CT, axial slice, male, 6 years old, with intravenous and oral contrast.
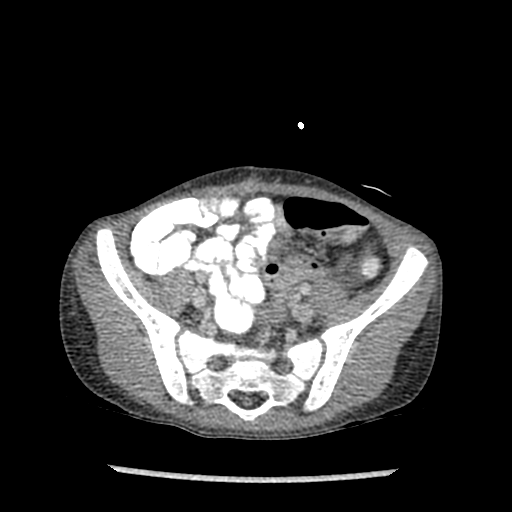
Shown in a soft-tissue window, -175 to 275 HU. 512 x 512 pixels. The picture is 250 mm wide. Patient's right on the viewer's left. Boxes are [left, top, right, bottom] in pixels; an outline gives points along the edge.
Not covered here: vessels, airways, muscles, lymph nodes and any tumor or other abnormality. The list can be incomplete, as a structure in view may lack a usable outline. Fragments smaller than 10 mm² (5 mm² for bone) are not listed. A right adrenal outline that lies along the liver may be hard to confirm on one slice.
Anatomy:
| Organ or tissue | Where |
|---|---|
| Small intestine | outline 230,195 266,196 272,201 275,221 274,236 258,268 266,289 264,299 253,314 251,327 241,333 222,331 216,326 208,287 202,275 183,271 157,277 144,275 134,267 130,250 136,225 159,208 182,199 |
| Large intestine | outline 288,195 339,201 366,216 377,236 382,266 375,278 349,288 309,279 301,281 280,329 273,335 267,335 255,324 256,315 266,303 268,293 268,285 260,269 278,232 276,205 |
| Bones | outline 101,229 111,231 120,263 138,293 152,307 174,320 179,326 179,331 174,336 176,357 184,372 187,398 192,403 176,400 167,390 156,364 145,326 119,298 103,274 97,253 97,234; outline 186,330 200,337 211,338 217,344 231,344 240,351 249,349 268,354 264,357 213,354 204,363 206,368 216,373 224,372 237,360 254,360 263,362 277,376 285,376 294,369 288,355 292,347 317,339 322,350 317,368 308,379 302,380 303,389 291,401 274,405 252,420 246,420 223,404 206,400 200,389 192,383 194,374 185,366 178,345 179,337 with a hole 233,388 252,391 261,389 270,397 260,407 244,410 227,397 226,394; outline 410,247 422,253 427,260 420,276 406,293 368,323 354,338 328,399 315,409 306,409 305,403 313,381 325,361 326,343 321,337 322,334 328,328 360,316 372,305 391,282 |
| Skin surface | outline 236,166 284,168 311,174 410,224 433,243 443,276 439,339 427,380 408,403 376,419 310,437 226,439 197,435 129,415 93,393 80,380 70,363 60,331 60,284 66,261 78,237 99,218 136,206 203,174 |